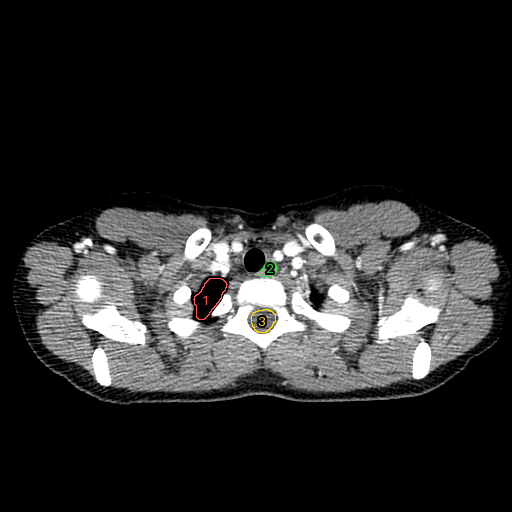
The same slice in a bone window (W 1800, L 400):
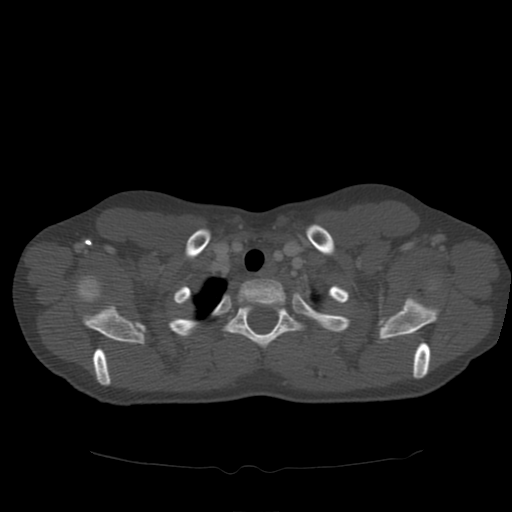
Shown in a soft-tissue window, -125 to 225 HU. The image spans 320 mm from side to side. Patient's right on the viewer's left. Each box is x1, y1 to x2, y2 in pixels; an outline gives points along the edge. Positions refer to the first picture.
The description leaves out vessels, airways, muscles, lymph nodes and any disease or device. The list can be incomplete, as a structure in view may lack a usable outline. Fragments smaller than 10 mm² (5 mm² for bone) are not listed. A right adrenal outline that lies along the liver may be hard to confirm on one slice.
Transverse CT slice, boy, 11 years old, IV and oral contrast given.
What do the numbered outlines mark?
1: right lung
2: esophagus
3: vertebral canal
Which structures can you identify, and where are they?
Vertebral canal: x1=251 y1=309 x2=275 y2=332
Right lung: outline [209, 278, 221, 278, 227, 284, 225, 290, 221, 295, 221, 298, 209, 314, 204, 319, 198, 319, 196, 317, 196, 306, 194, 304, 193, 299, 194, 296, 201, 290, 204, 283]; area 3.4 cm²
Esophagus: x1=259 y1=261 x2=277 y2=276
Bone: x1=77 y1=276 x2=100 y2=301; outline [111, 305, 115, 306, 115, 309, 121, 316, 133, 323, 139, 322, 145, 327, 145, 331, 143, 333, 144, 342, 142, 344, 114, 340, 84, 324, 83, 318, 85, 315, 91, 316, 106, 306]; x1=92 y1=348 x2=110 y2=385; x1=168 y1=317 x2=197 y2=336; x1=173 y1=285 x2=190 y2=304; x1=185 y1=228 x2=210 y2=259; x1=212 y1=295 x2=231 y2=315; outline [262, 278, 273, 279, 281, 284, 285, 294, 283, 307, 290, 316, 303, 326, 300, 330, 284, 332, 264, 348, 241, 334, 223, 330, 223, 327, 229, 321, 229, 317, 234, 317, 237, 313, 239, 307, 238, 294, 241, 285, 246, 281] with a hole [254, 303, 270, 305, 277, 311, 277, 323, 268, 333, 256, 333, 247, 323, 248, 313]; outline [295, 292, 298, 292, 301, 295, 302, 299, 316, 312, 331, 313, 346, 317, 349, 320, 348, 326, 344, 330, 339, 332, 327, 330, 314, 319, 302, 313, 297, 313, 292, 307, 292, 295]; x1=306 y1=224 x2=334 y2=255; x1=328 y1=285 x2=349 y2=304; outline [409, 297, 417, 300, 426, 307, 431, 306, 436, 308, 439, 311, 437, 313, 436, 320, 427, 323, 412, 334, 389, 337, 387, 341, 380, 339, 380, 326, 378, 324, 380, 320, 382, 318, 387, 319, 398, 312, 402, 308, 405, 300]; x1=412 y1=341 x2=431 y2=378
Body surface (skin): outline [365, 184, 398, 189, 480, 230, 494, 243, 510, 268, 510, 297, 497, 337, 457, 374, 427, 393, 398, 399, 322, 403, 256, 395, 200, 403, 117, 404, 81, 391, 52, 371, 32, 350, 22, 331, 14, 305, 13, 287, 25, 249, 45, 229, 112, 196, 130, 191, 149, 191, 189, 202, 261, 212]